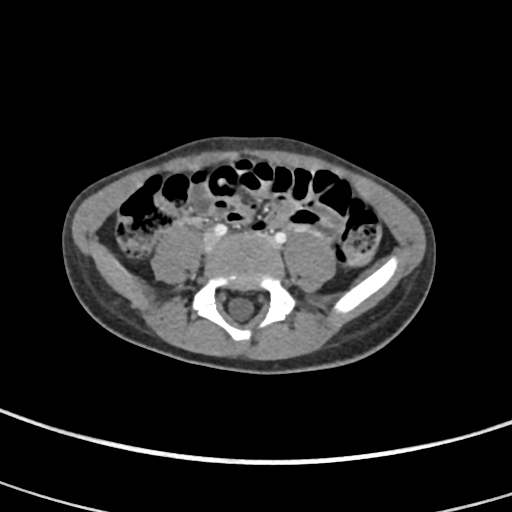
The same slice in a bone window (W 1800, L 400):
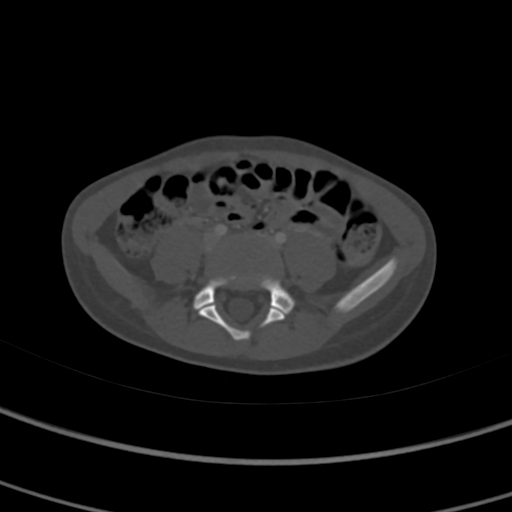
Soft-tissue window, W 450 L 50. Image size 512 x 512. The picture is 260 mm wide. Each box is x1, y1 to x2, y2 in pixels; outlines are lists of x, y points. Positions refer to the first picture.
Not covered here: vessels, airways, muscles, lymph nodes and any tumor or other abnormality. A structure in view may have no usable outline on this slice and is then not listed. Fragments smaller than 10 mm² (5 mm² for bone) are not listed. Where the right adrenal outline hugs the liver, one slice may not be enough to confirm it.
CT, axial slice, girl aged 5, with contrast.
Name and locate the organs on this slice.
Small bowel: outline [234, 157, 324, 168, 342, 176, 351, 184, 352, 194, 335, 241, 330, 243, 311, 231, 273, 228, 253, 232, 242, 223, 230, 224, 218, 215, 208, 215, 200, 227, 177, 226, 190, 200, 190, 172] with a hole [257, 197, 269, 199, 272, 209, 253, 223, 251, 220, 258, 207]
Large bowel: outline [153, 173, 186, 174, 190, 184, 187, 203, 172, 229, 158, 238, 153, 253, 144, 260, 133, 260, 122, 252, 115, 236, 117, 210, 119, 205]; outline [354, 196, 363, 198, 374, 209, 381, 222, 381, 234, 377, 249, 366, 264, 359, 267, 346, 267, 336, 261, 334, 249, 342, 232, 350, 201]
Bone: outline [218, 278, 223, 278, 226, 280, 226, 282, 216, 286, 214, 289, 214, 303, 217, 312, 228, 325, 239, 330, 248, 330, 250, 335, 247, 339, 234, 339, 223, 327, 206, 317, 201, 316, 198, 313, 198, 311, 193, 307, 194, 298, 196, 294, 210, 280]; outline [265, 277, 271, 278, 273, 280, 278, 280, 280, 286, 287, 292, 294, 301, 294, 304, 290, 311, 285, 315, 285, 317, 282, 320, 273, 321, 264, 326, 261, 326, 260, 324, 265, 319, 269, 310, 271, 300, 270, 291, 261, 285, 261, 282]; outline [392, 258, 394, 258, 396, 261, 395, 269, 382, 286, 348, 311, 343, 312, 339, 311, 336, 308, 336, 304, 348, 292, 377, 271]
Body surface (skin): outline [214, 136, 274, 136, 306, 142, 379, 176, 404, 191, 421, 207, 435, 241, 434, 272, 421, 307, 397, 336, 371, 355, 346, 365, 295, 373, 254, 374, 197, 365, 145, 349, 118, 337, 90, 316, 70, 285, 62, 253, 63, 225, 75, 198, 105, 176, 181, 144]